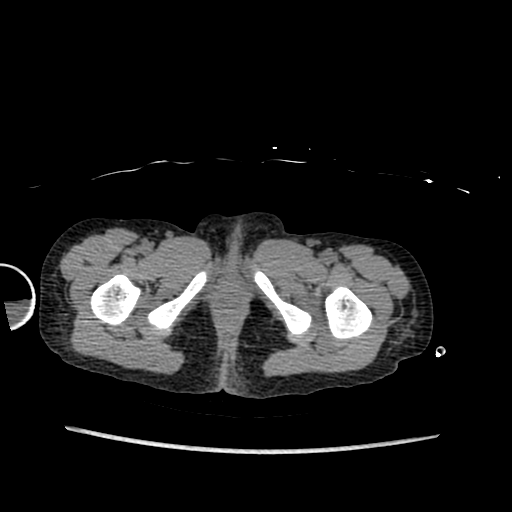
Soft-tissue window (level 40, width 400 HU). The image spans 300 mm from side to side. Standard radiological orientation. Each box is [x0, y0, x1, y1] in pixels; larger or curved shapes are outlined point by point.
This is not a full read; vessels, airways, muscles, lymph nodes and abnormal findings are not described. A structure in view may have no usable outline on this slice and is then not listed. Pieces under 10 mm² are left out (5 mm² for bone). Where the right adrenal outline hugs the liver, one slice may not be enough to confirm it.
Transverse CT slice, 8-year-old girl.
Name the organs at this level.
Right proximal femur and left proximal femur.
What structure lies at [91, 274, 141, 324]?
Right proximal femur.
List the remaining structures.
Left proximal femur: [325, 286, 371, 338]
Other bones: outline 201,272 204,272 205,274 205,281 203,285 179,311 173,321 166,328 159,328 151,323 148,318 149,314 156,308 179,297 196,275; outline 259,271 269,280 273,290 282,301 295,306 309,315 310,322 308,327 304,331 296,334 292,333 288,328 278,308 256,282 255,275
Skin surface: outline 250,212 274,216 290,234 340,232 387,240 404,248 419,265 431,295 433,328 429,344 384,377 370,383 263,399 229,394 175,393 115,379 68,363 46,344 39,327 42,265 54,243 71,226 92,218 148,218 193,232 202,220 214,214 233,216